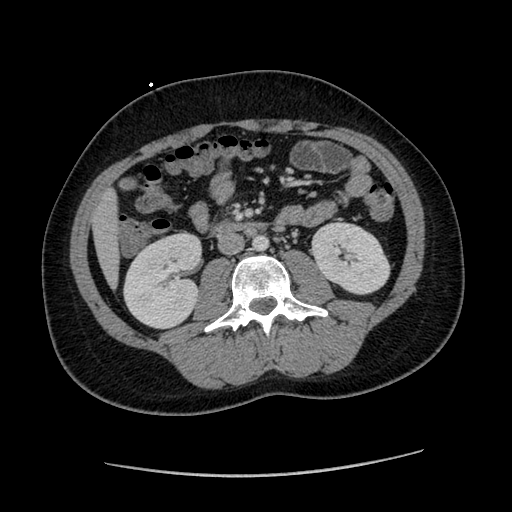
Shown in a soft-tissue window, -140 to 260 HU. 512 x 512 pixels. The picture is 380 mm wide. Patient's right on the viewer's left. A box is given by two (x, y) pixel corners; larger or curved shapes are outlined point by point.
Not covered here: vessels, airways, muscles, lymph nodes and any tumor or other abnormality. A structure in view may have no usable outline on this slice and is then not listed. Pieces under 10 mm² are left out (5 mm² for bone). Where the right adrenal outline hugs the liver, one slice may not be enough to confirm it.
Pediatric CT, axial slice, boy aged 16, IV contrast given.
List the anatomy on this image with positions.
Liver: (91, 187)-(118, 289)
Large bowel: outline (121, 209) (125, 210) (139, 220) (160, 215) (169, 216) (173, 222) (173, 229) (169, 233) (150, 240) (132, 256) (128, 257) (122, 253) (120, 248) (119, 212); (363, 179)-(395, 221)
Gallbladder: (120, 179)-(133, 189)
Right kidney: outline (182, 233) (195, 236) (200, 244) (199, 259) (187, 274) (197, 288) (197, 296) (190, 312) (181, 322) (172, 327) (154, 327) (142, 322) (129, 309) (123, 293) (126, 274) (143, 249) (166, 237)
Small bowel: outline (222, 135) (251, 141) (259, 137) (273, 146) (265, 155) (251, 160) (232, 159) (227, 163) (234, 180) (233, 194) (227, 201) (217, 202) (210, 196) (207, 175) (193, 177) (183, 171) (168, 175) (162, 182) (175, 204) (174, 207) (150, 213) (137, 208) (137, 200) (144, 190) (140, 170) (145, 162) (160, 154) (170, 153) (178, 146) (214, 141); (188, 200)-(209, 234); outline (299, 140) (331, 141) (352, 154) (362, 155) (370, 166) (371, 183) (362, 194) (351, 198) (314, 225) (280, 228) (277, 225) (277, 219) (285, 210) (303, 206) (317, 199) (330, 199) (340, 194) (350, 176) (346, 169) (337, 173) (325, 173) (295, 166) (291, 162) (291, 152) (294, 144)
Duodenum: (212, 219)-(261, 235)
Left kidney: outline (331, 222) (344, 222) (355, 226) (372, 235) (379, 243) (387, 258) (389, 271) (384, 282) (374, 290) (363, 294) (350, 291) (328, 279) (317, 264) (312, 247) (314, 236)
Bone: outline (255, 256) (267, 256) (278, 261) (288, 275) (289, 290) (293, 297) (302, 303) (325, 310) (327, 315) (309, 315) (299, 320) (289, 319) (279, 313) (272, 318) (267, 332) (264, 331) (262, 323) (255, 319) (251, 319) (245, 325) (240, 323) (235, 329) (230, 325) (224, 325) (206, 331) (207, 326) (232, 306) (232, 278) (236, 267) (242, 260) with a hole (270, 295) (277, 300) (277, 305) (267, 315) (260, 315) (248, 307) (253, 298)
Body surface (skin): outline (248, 70) (296, 72) (338, 86) (381, 115) (430, 162) (447, 189) (461, 236) (464, 288) (455, 327) (441, 349) (420, 368) (393, 383) (358, 395) (335, 399) (270, 395) (228, 409) (196, 415) (154, 415) (109, 404) (88, 393) (68, 375) (54, 351) (48, 331) (42, 291) (42, 247) (56, 199) (88, 143) (124, 106) (159, 86)